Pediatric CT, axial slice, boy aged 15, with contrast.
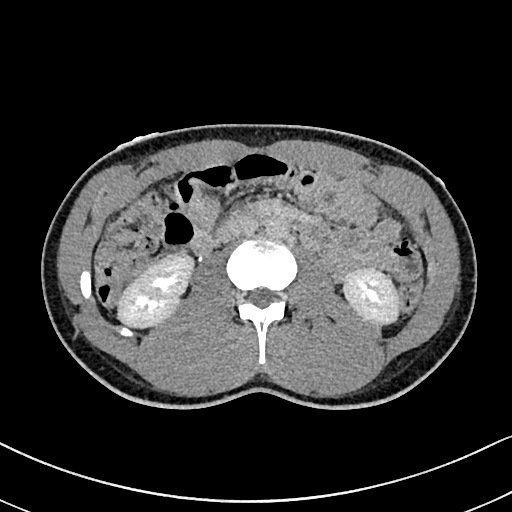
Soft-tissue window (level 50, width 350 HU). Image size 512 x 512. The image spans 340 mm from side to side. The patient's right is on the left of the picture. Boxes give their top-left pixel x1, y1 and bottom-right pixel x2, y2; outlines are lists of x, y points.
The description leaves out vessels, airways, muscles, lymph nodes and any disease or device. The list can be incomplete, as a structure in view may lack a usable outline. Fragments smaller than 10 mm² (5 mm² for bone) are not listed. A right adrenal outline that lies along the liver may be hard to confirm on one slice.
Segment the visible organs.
- Spinal canal: x1=250 y1=288 x2=273 y2=308
- Small intestine: outline [253, 151, 343, 176, 366, 186, 380, 201, 382, 210, 400, 223, 419, 251, 422, 264, 419, 277, 398, 282, 378, 267, 365, 265, 346, 272, 336, 283, 298, 235, 300, 222, 322, 226, 323, 218, 303, 209, 289, 189, 276, 185, 243, 187, 230, 192, 217, 213, 213, 248, 204, 256, 174, 250, 155, 260, 144, 251, 106, 239, 104, 232, 107, 226, 145, 194, 160, 191, 188, 170, 227, 162]
- Large intestine: x1=94 y1=242 x2=150 y2=309; x1=400 y1=278 x2=422 y2=315
- Right kidney: outline [175, 252, 188, 254, 193, 259, 194, 265, 174, 311, 160, 322, 148, 327, 136, 328, 123, 324, 117, 312, 120, 298, 126, 287, 158, 260]
- Left kidney: x1=342 y1=267 x2=399 y2=324
- Bones: x1=80 y1=272 x2=90 y2=296; x1=121 y1=328 x2=130 y2=335; outline [259, 239, 265, 239, 275, 245, 285, 247, 295, 260, 297, 268, 295, 276, 282, 289, 270, 289, 265, 286, 241, 289, 236, 286, 228, 275, 226, 267, 234, 250, 246, 241, 255, 242]; outline [275, 302, 282, 302, 284, 304, 283, 316, 280, 319, 270, 322, 267, 326, 265, 334, 264, 361, 261, 362, 260, 347, 256, 327, 251, 320, 243, 319, 240, 316, 239, 308, 243, 304, 252, 304, 260, 309, 263, 309]
- Skin surface: outline [209, 124, 297, 124, 364, 136, 408, 154, 444, 184, 463, 215, 473, 241, 477, 287, 473, 309, 461, 337, 423, 380, 394, 399, 355, 409, 310, 407, 268, 393, 250, 393, 195, 409, 169, 409, 122, 397, 94, 378, 71, 355, 48, 315, 40, 275, 44, 241, 60, 204, 78, 178, 119, 145, 146, 134]